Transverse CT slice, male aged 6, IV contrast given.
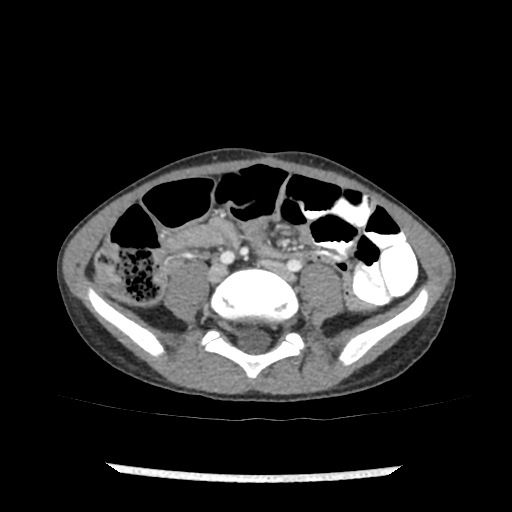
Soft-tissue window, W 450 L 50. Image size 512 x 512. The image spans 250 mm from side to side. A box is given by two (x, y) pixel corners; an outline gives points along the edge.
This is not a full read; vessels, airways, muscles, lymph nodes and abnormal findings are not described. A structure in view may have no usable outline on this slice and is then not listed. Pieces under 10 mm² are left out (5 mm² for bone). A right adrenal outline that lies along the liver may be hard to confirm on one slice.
On this slice:
Small intestine: (164, 217)-(239, 253); (213, 171)-(255, 208); outline (295, 172) (366, 192) (387, 209) (403, 231) (417, 260) (415, 282) (405, 294) (379, 305) (360, 299) (354, 292) (353, 265) (349, 260) (320, 253) (300, 242) (297, 232) (279, 216) (282, 192). Large intestine: outline (206, 174) (215, 178) (211, 209) (206, 216) (173, 229) (166, 229) (155, 221) (164, 254) (165, 288) (160, 301) (150, 307) (140, 307) (103, 292) (94, 279) (93, 263) (124, 207) (131, 201) (141, 204) (141, 195) (159, 182); outline (255, 162) (274, 164) (290, 173) (281, 189) (263, 242) (281, 252) (310, 252) (344, 260) (351, 269) (353, 295) (362, 302) (375, 305) (375, 309) (361, 312) (349, 310) (344, 303) (342, 276) (329, 264) (304, 258) (265, 257) (254, 250) (252, 240) (232, 219) (227, 206) (230, 204) (241, 208) (256, 197) (253, 186) (236, 171) (239, 166). Bones at outline (90, 289) (116, 311) (149, 331) (158, 341) (163, 350) (157, 355) (151, 354) (117, 326) (98, 313) (89, 299) (88, 294); outline (209, 331) (216, 331) (226, 343) (249, 355) (262, 355) (273, 351) (285, 340) (285, 337) (289, 333) (296, 333) (301, 338) (303, 347) (298, 354) (276, 360) (262, 368) (255, 377) (249, 377) (246, 371) (235, 361) (216, 352) (208, 351) (205, 348) (205, 345) (201, 342); outline (248, 269) (269, 271) (281, 278) (295, 294) (297, 300) (295, 312) (289, 317) (281, 319) (258, 315) (224, 317) (219, 314) (211, 305) (212, 297) (217, 289) (232, 275); outline (422, 290) (425, 290) (427, 293) (427, 301) (423, 311) (416, 318) (387, 333) (355, 361) (345, 364) (340, 359) (344, 348) (351, 339) (395, 317) (406, 309). Skin surface at outline (222, 148) (265, 154) (303, 152) (326, 158) (381, 189) (438, 234) (453, 260) (454, 286) (441, 328) (417, 361) (384, 383) (347, 395) (295, 402) (245, 402) (211, 399) (146, 383) (115, 368) (90, 348) (73, 325) (58, 284) (58, 257) (66, 238) (90, 212) (125, 188) (179, 160).